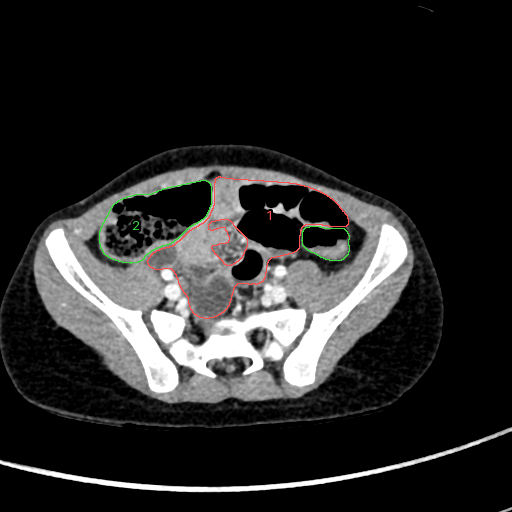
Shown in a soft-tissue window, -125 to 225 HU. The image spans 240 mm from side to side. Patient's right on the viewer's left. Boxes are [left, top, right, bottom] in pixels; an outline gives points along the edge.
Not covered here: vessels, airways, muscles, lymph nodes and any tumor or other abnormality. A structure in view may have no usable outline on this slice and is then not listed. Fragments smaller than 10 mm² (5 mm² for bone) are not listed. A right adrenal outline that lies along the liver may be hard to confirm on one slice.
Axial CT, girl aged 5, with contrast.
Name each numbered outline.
1: small intestine
2: large intestine
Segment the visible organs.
- Large intestine: outline 200,180 206,180 211,185 211,205 206,216 177,239 152,250 138,262 118,261 103,253 99,231 114,203 127,196 150,194; outline 309,226 344,228 349,235 348,254 341,260 329,260 307,250 302,245 301,240 303,229; 16.2 cm²
- Small intestine: outline 218,176 308,186 332,198 347,215 348,224 304,225 296,251 272,257 267,263 263,281 257,284 238,283 227,308 214,317 204,318 190,309 188,298 174,272 170,268 154,269 147,260 153,252 173,245 209,216 214,204 214,179 with a hole 221,219 229,220 247,240 242,256 230,265 225,264 211,247 229,240 224,227 208,228 212,221; 28.1 cm²
- Bones: outline 57,229 63,232 76,260 99,290 115,304 140,312 150,335 175,367 177,383 172,389 154,391 149,386 141,360 111,318 81,294 59,271 46,244 48,236; outline 285,309 302,310 305,321 301,332 281,348 280,357 274,358 266,352 276,340 273,333 266,327 255,326 245,333 245,337 260,356 262,365 255,371 248,372 253,362 247,356 216,357 206,363 211,376 178,362 171,353 172,345 159,337 151,320 154,311 181,317 183,328 180,338 194,347 200,347 214,334 226,336 231,333 228,327 220,325 222,321 243,322 255,315; outline 385,225 396,230 403,239 406,247 405,257 336,326 321,350 313,380 306,385 292,384 284,375 286,359 299,345 313,317 334,308 360,282 374,257
- Skin surface: outline 199,144 246,144 283,152 390,201 414,223 437,274 443,322 437,351 428,368 393,404 375,413 326,423 278,423 216,431 165,431 104,425 55,415 32,405 19,393 1,368 1,290 35,230 56,211 87,196 138,162 165,150